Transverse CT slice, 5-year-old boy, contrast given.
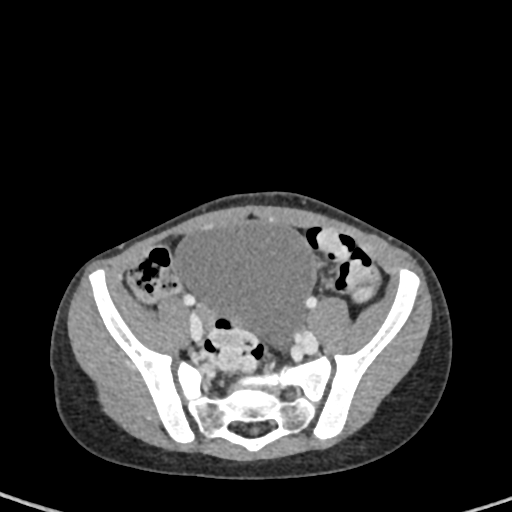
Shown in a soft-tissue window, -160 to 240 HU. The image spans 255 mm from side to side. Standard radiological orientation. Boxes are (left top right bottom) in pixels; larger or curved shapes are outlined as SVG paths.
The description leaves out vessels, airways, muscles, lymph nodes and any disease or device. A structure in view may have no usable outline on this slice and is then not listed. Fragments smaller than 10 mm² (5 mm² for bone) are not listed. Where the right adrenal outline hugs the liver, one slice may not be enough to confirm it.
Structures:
Large intestine: outline M157 244L165 245L171 252L175 270L183 286V293L169 295L157 303L147 305L133 294L127 284L126 274L129 266L135 260L149 247Z; outline M218 316L242 321L263 343V357L253 372L244 375L224 373L219 371L204 353L202 342L212 321Z; outline M317 225L333 226L347 233L373 260L381 275V287L374 300L357 304L337 293L334 286L336 263L321 251L314 249L302 232L306 227Z
Urinary bladder: outline M252 223L287 226L308 243L313 253L314 283L306 299L301 325L287 350L267 342L243 319L219 313L205 305L188 290L176 267V250L188 234Z
Skeleton: outline M100 269L104 272L110 299L131 333L148 349L171 358L172 380L183 414L193 434L191 441L180 442L170 435L141 373L107 329L89 279L92 273Z; outline M182 362L199 372L201 397L223 400L237 390H258L272 395L280 402H294L303 398L313 406V415L298 432L280 436L254 451L219 436L208 438L200 431V426L189 409L190 401L180 383L178 369Z with a hole M269 418L274 419L278 427L259 438H244L227 428L231 421Z; outline M323 356L329 362L330 371L322 394L317 401H312L299 385H282L279 382L274 385L266 383H242L243 380L251 377H264L274 374L278 376L285 369L294 368L317 360Z; outline M402 269L414 273L419 280L410 312L399 330L362 374L340 431L332 437L321 439L314 430L336 374L337 365L334 356L354 354L378 332L393 305Z
Outer skin contour: outline M260 191L292 192L325 202L397 238L426 260L441 286L452 328L449 376L433 413L414 436L390 454L353 469L310 477L269 480L183 477L124 467L90 453L64 427L53 392L51 331L69 282L97 254L190 208L227 195Z